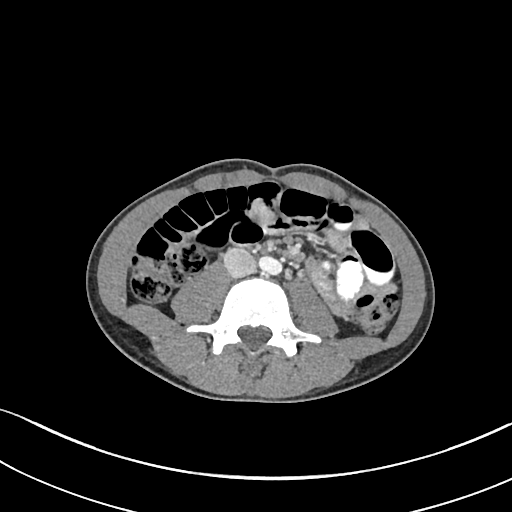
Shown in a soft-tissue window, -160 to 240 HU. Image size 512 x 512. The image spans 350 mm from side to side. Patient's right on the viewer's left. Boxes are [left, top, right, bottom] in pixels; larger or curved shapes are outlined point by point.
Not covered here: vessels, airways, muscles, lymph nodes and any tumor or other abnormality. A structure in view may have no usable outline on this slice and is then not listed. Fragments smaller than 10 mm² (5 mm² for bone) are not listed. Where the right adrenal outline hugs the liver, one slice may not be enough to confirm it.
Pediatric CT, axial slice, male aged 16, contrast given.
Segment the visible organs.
The small intestine is at outline 261,180 275,180 355,208 389,246 395,261 392,281 397,289 382,294 370,291 358,294 352,301 355,322 335,316 305,268 305,258 309,254 328,261 337,257 325,237 315,230 269,235 255,245 230,246 210,255 194,238 195,233 229,211 246,210 248,186. Large intestine: outline 234,185 246,186 247,207 228,210 192,234 192,239 209,259 205,267 179,285 164,302 150,304 136,298 129,285 130,261 137,240 149,224 189,194; [354, 293, 399, 335]. Bones at outline 254,278 278,285 285,295 294,326 302,332 317,336 320,341 299,340 295,343 296,352 289,356 281,347 268,343 272,331 267,326 246,324 237,329 240,340 225,344 220,353 216,354 213,351 214,337 211,333 187,330 190,326 207,326 216,322 232,287. Skin surface: outline 231,158 253,160 268,166 310,164 325,168 376,198 407,227 425,255 434,290 431,320 423,338 408,357 367,383 325,397 291,403 225,401 196,395 165,381 132,361 109,340 92,313 86,291 88,260 103,230 124,208 158,186 199,166.